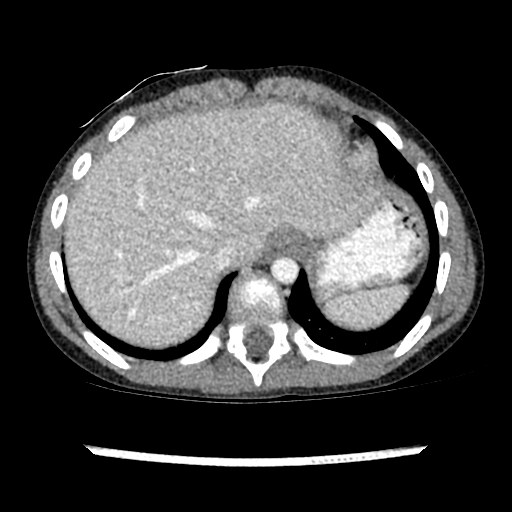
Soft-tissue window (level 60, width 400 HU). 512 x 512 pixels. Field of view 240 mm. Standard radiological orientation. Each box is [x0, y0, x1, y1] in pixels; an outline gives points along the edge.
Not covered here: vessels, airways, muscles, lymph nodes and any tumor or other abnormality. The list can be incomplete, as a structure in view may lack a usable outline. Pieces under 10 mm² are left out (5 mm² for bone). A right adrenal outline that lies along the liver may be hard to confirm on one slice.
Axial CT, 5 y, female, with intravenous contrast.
Outlined structures:
| Label | Position |
|---|---|
| Vertebral canal | outline 256,324 266,325 273,332 271,346 264,355 256,355 250,353 246,349 243,342 244,330 248,326 |
| Right lung | outline 84,317 101,332 110,338 129,347 132,352 143,351 148,354 146,356 143,356 116,348 105,341 88,324; outline 226,279 228,279 229,281 227,286 227,292 225,294 225,308 223,310 221,318 214,325 211,326 206,337 194,349 189,351 184,349 180,354 175,354 172,351 170,354 170,351 175,351 181,346 188,344 191,340 193,340 204,331 216,309 216,303 218,300 218,290 |
| Left lung | outline 364,123 373,127 395,149 415,173 425,193 434,222 436,269 433,286 419,316 398,339 378,349 369,349 368,343 364,341 358,351 343,351 335,345 328,347 324,341 315,341 306,327 292,316 290,297 298,279 304,276 309,299 327,324 351,335 357,344 360,337 385,328 410,303 423,282 432,259 433,238 424,208 416,196 396,178 396,173 390,174 385,169 380,148 |
| Heart | outline 328,114 336,114 349,120 371,139 377,152 379,173 371,177 355,177 347,171 339,159 328,135 325,125 325,117 |
| Esophagus | outline 284,224 287,224 294,228 305,236 311,243 311,247 308,253 300,260 295,259 287,254 283,254 276,258 268,258 264,255 264,245 270,232 274,228 |
| Liver | outline 278,101 296,102 313,109 344,171 354,179 381,180 387,188 357,222 327,237 312,239 287,222 274,225 267,232 253,261 230,267 217,277 205,323 184,341 168,347 143,347 105,330 79,301 68,276 66,262 64,234 67,213 75,191 89,170 116,143 159,120 195,110 |
| Spleen | outline 399,284 406,284 410,289 410,294 403,305 378,327 368,330 346,329 330,321 322,311 323,306 329,300 343,294 |
| Stomach | outline 387,190 402,194 419,216 425,238 425,254 421,263 396,283 344,292 319,305 312,269 306,262 315,243 354,227 |
| Bone | [50, 252, 63, 289]; [51, 195, 67, 226]; [72, 154, 91, 179]; outline 87,332 91,333 111,348 124,360 127,366 125,368 119,367 98,353 86,340 85,334; [109, 116, 133, 141]; outline 212,336 216,337 219,343 217,348 211,355 196,363 185,364 182,362 182,359 184,357 197,350; outline 277,322 284,324 287,328 286,339 288,349 268,367 262,375 261,381 257,384 246,366 228,349 230,329 236,325 241,325 243,327 242,343 245,348 246,359 254,364 262,364 265,363 269,358 269,350 274,340 272,325; outline 252,280 265,280 273,287 279,301 277,306 273,307 262,300 255,303 248,303 243,298 242,292 244,286; outline 299,330 302,330 315,344 325,349 349,356 352,360 349,363 338,364 306,358 301,352 299,346 294,339 295,334; [378, 122, 401, 147]; outline 426,316 429,318 430,321 429,325 421,337 407,351 400,355 396,355 395,352 406,335 421,319; [417, 164, 433, 191]; [434, 202, 447, 234]; [436, 253, 450, 291] |
| Body surface (skin) | outline 281,65 319,68 359,84 410,122 442,157 471,207 483,249 483,285 470,323 450,347 415,373 390,385 344,395 269,401 202,401 132,391 92,375 71,360 50,338 37,315 29,288 27,251 30,228 40,195 53,169 94,116 135,88 189,68 241,69 |